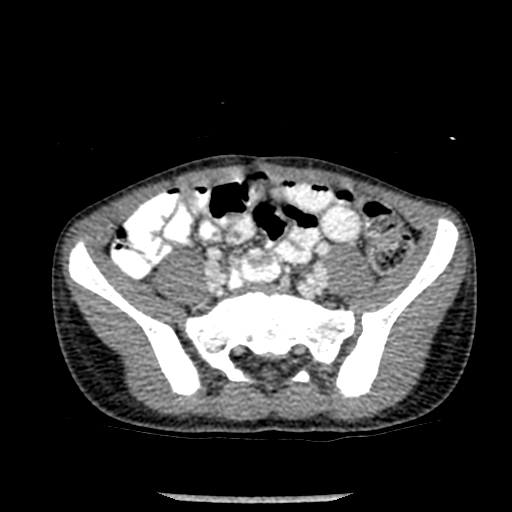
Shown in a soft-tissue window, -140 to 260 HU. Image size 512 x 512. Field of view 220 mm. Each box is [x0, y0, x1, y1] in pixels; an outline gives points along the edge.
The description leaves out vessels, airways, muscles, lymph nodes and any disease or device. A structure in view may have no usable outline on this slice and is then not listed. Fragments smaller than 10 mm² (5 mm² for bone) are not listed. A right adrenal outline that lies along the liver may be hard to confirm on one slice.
Axial CT image, male aged 5, with intravenous and oral contrast.
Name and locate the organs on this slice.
[{"structure": "small bowel", "location": ["outline 251,170 261,170 273,179 352,189 355,192 353,205 360,221 358,239 336,243 322,238 314,245 305,270 263,285 229,290 226,289 226,253 218,243 204,246 177,244 157,263 132,245 124,221 144,201 172,186 222,182"]},
{"structure": "large bowel", "location": ["outline 120,225 123,227 127,239 132,247 151,266 150,271 141,279 136,279 124,272 115,264 110,256 112,239 116,229", "outline 361,194 375,196 388,203 403,220 413,237 415,244 413,253 406,266 394,275 379,276 370,267 363,244 363,223 355,206 355,202"]},
{"structure": "bone", "location": ["outline 81,241 98,271 131,306 171,328 196,371 199,387 193,393 186,395 172,390 148,337 131,316 70,276 70,254", "outline 248,292 262,292 268,296 285,294 315,307 351,311 353,332 342,340 337,354 329,363 316,359 301,343 292,345 283,354 269,351 258,354 248,346 238,344 229,350 228,358 244,379 234,381 202,356 188,335 185,324 188,318 207,315 223,302", "[294, 370, 308, 382]", "outline 440,219 451,222 457,230 452,256 443,270 402,310 391,325 369,391 358,396 345,396 336,385 336,380 344,360 356,346 363,331 362,316 391,303 411,283 430,252"]},
{"structure": "body surface (skin)", "location": ["outline 225,154 301,156 325,160 441,201 462,216 471,233 475,251 475,332 463,372 438,406 411,421 364,432 180,433 119,421 100,411 86,398 66,365 53,318 52,261 63,228 87,206 130,184 193,160"]}]